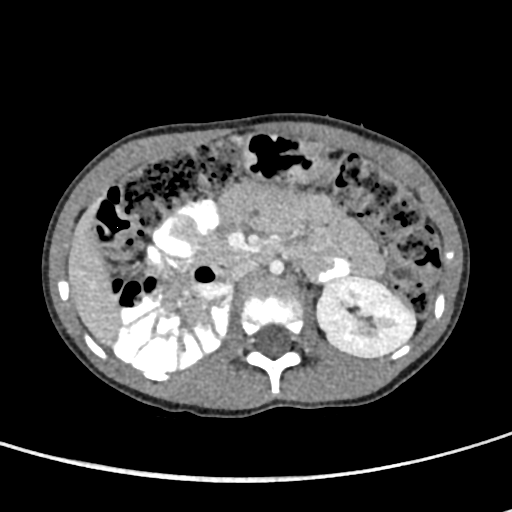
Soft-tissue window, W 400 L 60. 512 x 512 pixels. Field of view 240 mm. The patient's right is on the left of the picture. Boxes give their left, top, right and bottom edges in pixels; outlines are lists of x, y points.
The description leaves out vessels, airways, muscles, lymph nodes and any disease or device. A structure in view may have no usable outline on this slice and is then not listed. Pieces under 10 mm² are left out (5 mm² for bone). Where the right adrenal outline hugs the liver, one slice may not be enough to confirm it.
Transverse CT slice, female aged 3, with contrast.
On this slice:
Liver: outline (94, 204) (96, 206) (90, 225) (91, 239) (101, 270) (120, 313) (119, 329) (112, 345) (100, 342) (84, 324) (74, 303) (68, 279) (70, 253) (77, 224) (86, 210); 8.7 cm². The stomach is at outline (255, 132) (278, 133) (306, 142) (320, 155) (324, 164) (323, 171) (321, 174) (299, 183) (279, 183) (251, 175) (244, 163) (242, 141) (247, 135); 7.4 cm². Pancreas: outline (214, 232) (219, 232) (224, 236) (225, 242) (228, 247) (244, 252) (246, 255) (245, 259) (237, 265) (232, 265) (227, 260) (206, 251) (204, 248) (206, 239) (210, 234); 1.6 cm². Duodenum: left=190, top=254, right=234, bottom=299; outline (279, 245) (305, 246) (308, 249) (308, 253) (298, 261) (294, 260) (286, 251) (280, 251) (272, 261) (266, 265) (261, 265) (253, 261) (252, 256) (254, 254) (263, 250) (266, 247); 5.0 cm². Small intestine at outline (246, 178) (290, 185) (301, 194) (330, 198) (377, 244) (386, 268) (382, 278) (347, 274) (333, 277) (322, 285) (311, 283) (304, 269) (293, 264) (301, 262) (310, 253) (307, 245) (292, 243) (314, 231) (306, 222) (284, 235) (258, 233) (245, 224) (227, 234) (214, 230) (205, 237) (203, 252) (192, 259) (188, 279) (194, 292) (209, 302) (222, 300) (235, 287) (227, 333) (221, 346) (201, 361) (174, 372) (142, 371) (119, 358) (113, 349) (121, 330) (122, 310) (140, 306) (144, 296) (157, 294) (163, 287) (162, 279) (146, 264) (146, 255) (154, 242) (157, 227) (188, 203) (217, 199) (233, 183); 45.5 cm². Large intestine at outline (220, 137) (228, 139) (239, 149) (246, 175) (231, 183) (218, 197) (200, 197) (186, 202) (155, 227) (144, 265) (160, 279) (161, 287) (156, 292) (144, 294) (138, 305) (122, 307) (110, 287) (94, 243) (92, 223) (98, 199) (114, 182) (142, 164); outline (310, 142) (344, 148) (373, 160) (408, 187) (429, 210) (437, 228) (444, 265) (431, 310) (425, 319) (418, 317) (384, 283) (387, 266) (374, 236) (330, 196) (304, 193) (296, 187) (320, 177) (326, 169) (322, 154); 49.1 cm². Left kidney at outline (341, 277) (363, 277) (387, 288) (415, 318) (415, 328) (409, 339) (392, 352) (374, 358) (350, 355) (334, 347) (327, 340) (317, 319) (317, 307) (326, 285); 13.4 cm². The bones are at left=58, top=281, right=68, bottom=300; left=85, top=335, right=105, bottom=358; left=144, top=372, right=168, bottom=380; left=242, top=296, right=302, bottom=334; outline (252, 352) (259, 352) (272, 361) (278, 359) (288, 352) (293, 352) (297, 354) (299, 357) (298, 363) (295, 365) (287, 366) (280, 372) (278, 381) (279, 390) (277, 393) (272, 392) (270, 377) (267, 371) (259, 366) (253, 365) (248, 362) (247, 357); left=392, top=345, right=409, bottom=358; left=435, top=295, right=443, bottom=317. Skin surface: outline (292, 112) (330, 116) (383, 134) (417, 154) (445, 187) (463, 222) (469, 248) (465, 299) (445, 342) (410, 378) (370, 403) (321, 409) (276, 409) (233, 421) (159, 409) (101, 380) (62, 339) (51, 319) (42, 287) (44, 239) (53, 212) (67, 187) (102, 150) (139, 130) (173, 123).